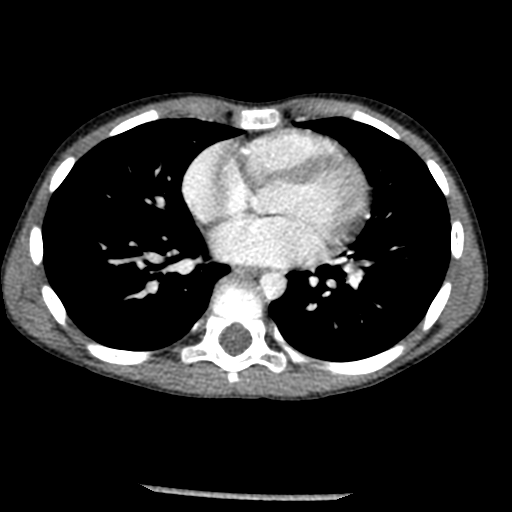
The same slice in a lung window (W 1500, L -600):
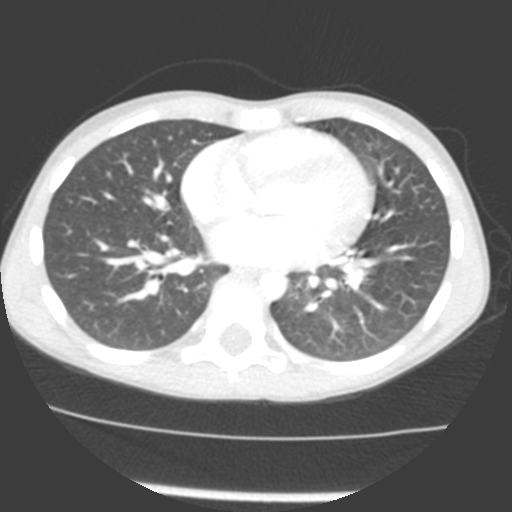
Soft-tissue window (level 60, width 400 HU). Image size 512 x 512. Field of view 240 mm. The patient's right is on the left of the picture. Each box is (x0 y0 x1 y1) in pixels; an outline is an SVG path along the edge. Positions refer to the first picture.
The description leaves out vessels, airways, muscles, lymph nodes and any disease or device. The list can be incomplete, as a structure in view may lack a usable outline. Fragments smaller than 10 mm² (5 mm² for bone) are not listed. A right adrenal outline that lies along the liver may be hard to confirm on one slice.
Transverse CT slice, 6 y, male, with intravenous and oral contrast.
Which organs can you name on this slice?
Vertebral canal, right lung, left lung, heart and esophagus.
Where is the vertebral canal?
Outline M234 324H240L247 329L250 335V344L244 352L236 355H231L223 350L220 344V336L227 327Z.
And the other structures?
- Right lung: outline M180 118L214 122L240 131L202 149L181 178V197L203 239L206 253L170 261L180 253L175 248L164 254L146 250L130 258L110 259L109 262L117 265L132 261L141 270L149 264L160 267L151 269V277L143 288L129 296L137 299L158 291V274L174 272L184 276L197 266L210 263L224 264L229 269L213 284L204 311L175 341L155 349L110 347L96 341L76 325L48 280L42 239L48 204L74 165L102 141L148 122Z with a hole M154 195L165 199V209L145 201Z
- Left lung: outline M333 117L367 124L409 147L425 164L441 191L450 225L448 266L422 318L390 347L349 361L321 359L298 350L284 338L268 310L270 303L285 292L287 275L292 271L309 272L307 282L314 287L320 280L316 275L320 266H338L345 273L346 283L356 289L364 277V269L370 264L367 260L355 259L350 246L371 216L373 189L357 160L344 146L329 135L301 125L310 120Z with a hole M328 278H332L337 286L324 296Z
- Heart: outline M282 128L312 130L334 140L348 152L369 187L370 202L365 217L340 252L307 269L222 261L208 250L183 197L185 174L198 154L218 142Z
- Esophagus: (234 267 265 283)
- Bone: (29 227 42 264); outline M44 286H47L53 291L63 306L65 317L64 322L62 324L54 317L43 299L42 288Z; (49 157 74 191); outline M89 345H99L115 350L143 352L147 353V356L145 359L135 364L111 363L95 356L89 350Z; (110 110 157 135); outline M234 284L236 288L250 292L259 302L258 319L265 329L263 339L270 350L285 357L282 370L275 372L266 365L253 363L237 371L238 379L231 382L228 379L229 372L211 360L186 362L182 359V351L185 348L196 346L203 340L208 319L216 315L213 306L217 295L223 292L222 287Z with a hole M232 323L243 326L252 337L249 346L235 356L227 353L219 344L220 334Z; outline M264 108H275L279 113L280 122L275 127H272L270 125L266 127L246 126L245 129L242 127V112L258 111Z; (274 328 283 341); (284 346 304 361); outline M396 346L403 347L401 353L379 369L372 372L364 374H340L334 373L326 368V366L329 363H345L362 360L385 352Z; outline M355 111L362 112L378 119L394 130L399 137H394L369 123L355 119L353 117Z; outline M446 283H449L450 285V292L447 301L435 321L428 328L424 329V323L430 305Z; (427 160 449 194); (451 221 463 258)
- Body surface (skin): outline M178 92L205 93L247 101L312 93L350 94L391 106L420 124L452 162L481 231L487 260V290L475 318L437 351L383 381L327 397L290 401L196 398L163 393L100 375L60 359L28 340L14 326L1 302V252L43 169L58 147L94 117L127 102Z